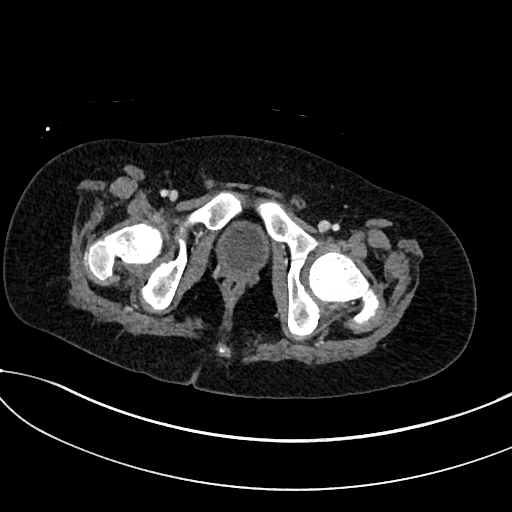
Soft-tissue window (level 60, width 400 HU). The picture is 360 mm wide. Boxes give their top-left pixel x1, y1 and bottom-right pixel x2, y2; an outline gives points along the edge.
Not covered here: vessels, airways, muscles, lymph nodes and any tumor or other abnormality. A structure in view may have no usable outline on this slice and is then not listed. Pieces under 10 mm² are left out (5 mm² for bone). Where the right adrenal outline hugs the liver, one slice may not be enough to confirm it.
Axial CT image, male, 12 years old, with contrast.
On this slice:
Bladder: x1=216 y1=220 x2=269 y2=277. Rectum at x1=222 y1=277 x2=244 y2=299. Upper right femur at outline [137, 223, 152, 224, 160, 231, 163, 244, 158, 257, 151, 263, 127, 264, 117, 256, 110, 277, 105, 280, 98, 279, 84, 265, 83, 255, 85, 251, 100, 238]. The upper left femur is at outline [332, 252, 343, 254, 355, 263, 379, 300, 375, 315, 363, 324, 358, 324, 353, 319, 363, 308, 363, 301, 360, 298, 344, 302, 324, 302, 318, 299, 310, 289, 309, 270, 311, 265, 321, 255]. Remaining bones: outline [180, 240, 182, 240, 185, 245, 186, 263, 171, 301, 163, 309, 156, 309, 146, 301, 143, 296, 142, 289, 147, 284, 152, 273, 160, 265, 163, 263, 166, 264, 176, 259, 180, 251]; outline [221, 193, 231, 194, 239, 201, 239, 205, 241, 208, 220, 228, 210, 229, 202, 221, 191, 222, 189, 220, 189, 218, 194, 212]; outline [265, 203, 277, 204, 296, 225, 316, 242, 316, 245, 307, 253, 300, 268, 299, 281, 304, 291, 317, 306, 319, 317, 313, 330, 302, 336, 292, 333, 287, 321, 287, 276, 293, 261, 292, 253, 287, 242, 277, 241, 269, 234, 260, 212, 260, 205]. The body surface (skin) is at outline [218, 135, 260, 138, 300, 148, 381, 188, 418, 202, 440, 217, 463, 247, 475, 286, 473, 328, 459, 356, 431, 377, 389, 389, 323, 399, 248, 399, 216, 395, 124, 369, 28, 325, 14, 313, 1, 285, 1, 247, 22, 193, 42, 166, 62, 152, 93, 140, 169, 142].